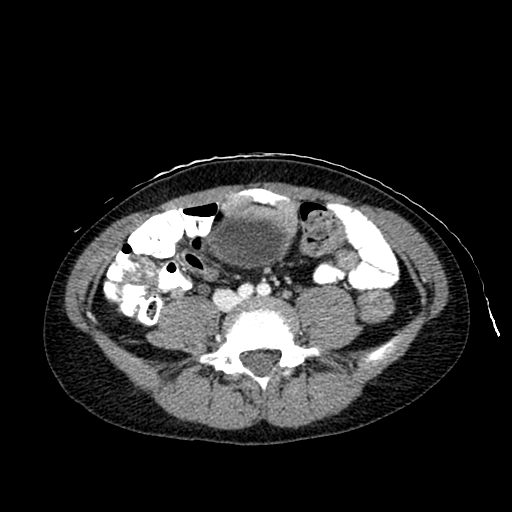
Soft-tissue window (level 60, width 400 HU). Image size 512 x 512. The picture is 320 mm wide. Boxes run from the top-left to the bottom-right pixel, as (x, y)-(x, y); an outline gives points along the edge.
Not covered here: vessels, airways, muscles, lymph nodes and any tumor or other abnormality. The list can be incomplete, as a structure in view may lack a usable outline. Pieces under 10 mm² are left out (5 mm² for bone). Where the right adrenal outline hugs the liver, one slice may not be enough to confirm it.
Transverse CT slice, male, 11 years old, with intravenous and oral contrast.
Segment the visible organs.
- Large intestine: outline (125, 242) (131, 245) (131, 250) (134, 253) (151, 256) (157, 261) (153, 278) (144, 292) (147, 298) (156, 295) (161, 300) (157, 321) (152, 325) (146, 325) (140, 320) (120, 315) (102, 293) (104, 274); outline (195, 237) (203, 238) (203, 254) (210, 261) (218, 266) (217, 278) (212, 282) (202, 280) (190, 274) (185, 270) (180, 262) (178, 253) (181, 247) (186, 246) (188, 242); outline (302, 199) (316, 200) (322, 203) (343, 223) (347, 238) (345, 245) (357, 253) (358, 260) (354, 267) (347, 270) (337, 268) (333, 264) (332, 251) (315, 258) (309, 258) (301, 254) (298, 243) (302, 232) (297, 205); outline (373, 289) (384, 290) (390, 293) (393, 298) (393, 309) (388, 318) (382, 323) (373, 325) (361, 320) (357, 310) (357, 301) (359, 297) (363, 293); 32.0 cm²
- Small intestine: outline (215, 201) (219, 203) (219, 211) (212, 222) (209, 234) (183, 236) (175, 243) (175, 252) (169, 258) (177, 262) (182, 275) (192, 287) (189, 289) (171, 287) (164, 292) (150, 294) (148, 290) (160, 265) (165, 260) (149, 253) (134, 251) (131, 243) (127, 241) (128, 237) (153, 215); outline (256, 188) (268, 189) (271, 192) (286, 196) (296, 202) (297, 228) (291, 245) (283, 257) (287, 237) (279, 221) (268, 215) (255, 213) (234, 212) (226, 217) (222, 215) (222, 203) (231, 194) (239, 190); outline (332, 201) (360, 210) (379, 229) (397, 263) (399, 276) (394, 285) (388, 288) (357, 289) (347, 277) (334, 283) (317, 283) (313, 280) (314, 271) (323, 263) (328, 262) (344, 273) (350, 272) (360, 263) (358, 251) (349, 246) (344, 221) (327, 206) (327, 203); 37.8 cm²
- Urinary bladder: outline (235, 214) (267, 218) (280, 224) (284, 232) (285, 242) (280, 255) (274, 261) (256, 267) (242, 267) (224, 262) (215, 255) (210, 245) (210, 239) (221, 224); 12.5 cm²
- Bones: outline (259, 309) (278, 312) (285, 320) (295, 345) (306, 349) (316, 348) (318, 351) (317, 354) (306, 355) (301, 363) (290, 368) (279, 364) (282, 353) (278, 348) (261, 347) (242, 351) (238, 356) (242, 365) (254, 376) (268, 378) (265, 388) (245, 372) (230, 374) (216, 369) (211, 363) (200, 361) (203, 355) (216, 352) (226, 342) (228, 331) (237, 321); (367, 342)-(392, 360)
- Skin surface: outline (236, 153) (288, 154) (359, 176) (405, 202) (445, 240) (459, 264) (467, 288) (469, 328) (456, 362) (417, 399) (394, 413) (350, 431) (287, 443) (238, 445) (130, 431) (95, 416) (62, 388) (44, 350) (44, 312) (56, 272) (79, 236) (111, 207) (151, 178) (202, 158)